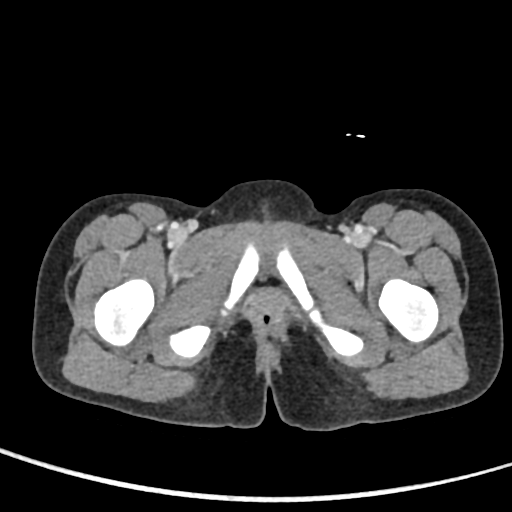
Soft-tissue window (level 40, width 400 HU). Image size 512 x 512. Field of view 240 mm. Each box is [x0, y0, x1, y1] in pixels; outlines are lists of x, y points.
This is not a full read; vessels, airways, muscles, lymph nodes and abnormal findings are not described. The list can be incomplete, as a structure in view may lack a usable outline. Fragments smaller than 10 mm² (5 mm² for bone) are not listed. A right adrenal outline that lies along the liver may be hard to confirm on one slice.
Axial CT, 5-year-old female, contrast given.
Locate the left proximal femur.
Outline 392,279 401,279 421,287 433,298 437,306 437,323 427,338 417,342 409,340 379,307 378,299 382,288 385,283.
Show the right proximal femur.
Outline 135,279 145,280 151,286 154,305 133,338 124,345 114,345 98,331 93,317 94,306 96,301 108,290.
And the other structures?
- Other bones: outline 198,325 205,326 209,329 209,333 200,350 191,357 185,357 176,353 170,345 170,337 174,334 177,334; outline 250,245 254,248 258,256 257,272 237,300 230,308 228,308 225,305 225,302 228,299 231,292 234,274 247,248; outline 285,249 289,253 289,255 300,272 307,291 311,297 312,306 309,309 305,309 303,307 281,275 277,267 277,258 280,252; outline 314,310 316,310 319,313 319,317 323,324 342,329 358,337 363,344 361,349 352,355 343,355 338,353 330,343 323,329 311,318 310,313
- Outer skin contour: outline 253,180 291,183 318,205 330,210 366,194 401,188 434,192 462,209 478,227 489,247 499,284 503,348 499,369 488,388 474,400 445,411 388,423 307,431 272,416 243,429 159,423 71,399 44,382 32,353 36,284 51,240 76,210 96,198 120,193 150,194 204,203 238,184